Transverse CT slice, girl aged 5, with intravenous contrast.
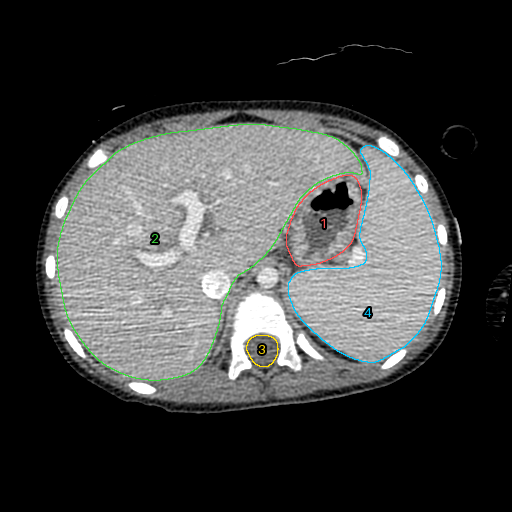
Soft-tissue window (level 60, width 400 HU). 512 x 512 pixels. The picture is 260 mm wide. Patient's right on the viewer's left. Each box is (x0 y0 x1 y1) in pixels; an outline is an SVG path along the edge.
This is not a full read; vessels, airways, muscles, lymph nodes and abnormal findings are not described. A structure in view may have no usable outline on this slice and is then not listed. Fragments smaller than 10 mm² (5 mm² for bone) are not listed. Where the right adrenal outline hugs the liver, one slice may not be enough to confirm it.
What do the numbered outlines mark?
1: stomach
2: liver
3: spinal canal
4: spleen
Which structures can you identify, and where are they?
[{"structure": "liver", "location": ["outline M237 124H265L332 136L354 153L362 173L345 172L328 177L299 199L271 248L232 283L221 306L219 324L209 352L196 369L178 377L148 380L131 377L106 366L88 350L73 329L60 288L57 246L74 198L102 164L129 144L170 132Z"]},
{"structure": "spinal canal", "location": ["(246 335 278 366)"]},
{"structure": "stomach", "location": ["outline M342 175L354 176L361 189V204L353 239L342 252L330 259L298 266L286 246V233L294 211L310 191Z"]},
{"structure": "spleen", "location": ["outline M365 145L385 152L414 184L431 218L441 260L439 283L425 323L404 347L375 362L349 357L322 340L300 319L288 295V282L297 272L316 268H348L365 261L366 252L359 238L370 178V171L360 153Z"]},
{"structure": "bones", "location": ["(45 255 56 277)", "(55 197 67 217)", "(64 329 84 357)", "(88 150 106 167)", "(129 382 155 394)", "outline M257 292L272 298L281 307L284 318L292 330L293 345L300 360V368L295 370L288 365H280L277 362L280 353L279 338L271 333L260 331L249 336L242 343L244 353L251 366L241 370L232 379L228 374L232 360L231 339L236 331L234 323L237 319L238 308L241 303L246 301V298Z", "(297 333 321 358)", "(378 137 398 155)", "(382 349 405 368)", "(415 175 427 192)", "(434 288 445 314)", "(437 225 447 244)"]},
{"structure": "skin surface", "location": ["outline M202 100H311L350 108L392 130L429 167L459 228L461 287L443 340L416 369L382 387L334 399L223 413H178L121 399L85 379L64 358L44 320L36 287L38 236L54 190L78 157L107 130L153 108Z"]}]